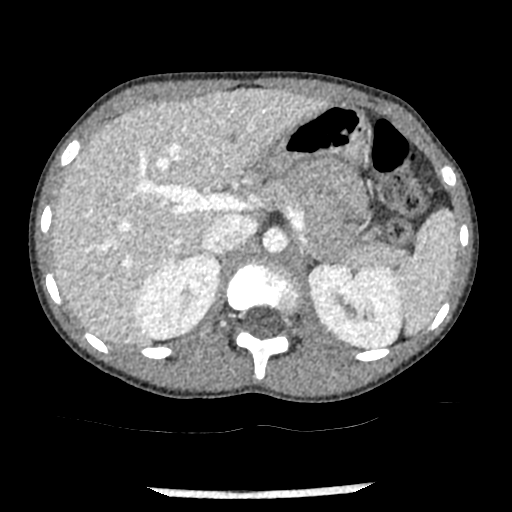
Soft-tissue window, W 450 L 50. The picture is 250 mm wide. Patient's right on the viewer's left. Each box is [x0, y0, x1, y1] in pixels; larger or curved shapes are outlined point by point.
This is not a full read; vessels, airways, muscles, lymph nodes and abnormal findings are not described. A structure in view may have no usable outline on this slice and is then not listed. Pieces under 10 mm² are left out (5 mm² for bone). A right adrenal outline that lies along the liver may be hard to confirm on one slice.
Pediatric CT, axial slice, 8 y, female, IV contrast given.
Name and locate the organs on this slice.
- Liver: outline 248,89 294,92 327,103 275,136 227,184 201,235 197,250 158,265 140,281 133,298 133,317 137,329 151,343 122,346 98,337 75,317 68,306 52,252 52,221 68,170 106,125 129,110
- Right kidney: outline 203,252 211,254 220,268 219,284 211,306 194,327 177,337 156,340 147,336 136,318 136,295 141,284 164,264
- Pancreas: outline 250,168 262,178 278,178 283,181 284,185 293,197 286,209 282,210 276,208 263,218 257,218 247,213 252,210 260,209 264,205 264,202 262,200 250,193 248,188 248,182 250,179 248,177 243,177 243,175; [343, 241, 407, 267]
- Spinal canal: [244, 306, 282, 339]
- Duodenum: [255, 154, 291, 176]
- Stomach: outline 331,105 357,108 365,117 365,148 363,159 358,166 335,153 308,157 293,157 283,151 261,154 283,132
- Small intestine: outline 330,155 338,156 359,170 368,201 367,217 357,228 363,243 339,264 320,261 312,253 305,230 306,212 292,206 294,194 283,179 294,162
- Left kidney: outline 323,265 344,266 350,270 379,266 389,269 397,277 403,289 404,309 399,333 391,344 373,349 354,347 340,341 326,329 314,308 308,287 310,272
- Large intestine: outline 381,117 398,128 414,147 416,160 412,166 413,171 432,199 429,212 414,219 413,238 406,246 395,245 388,238 386,222 395,214 378,197 369,160 374,124
- Spleen: outline 441,208 450,211 457,232 451,279 432,321 420,332 406,337 406,296 399,277 400,270 414,254 419,229 432,213
- Bones: [40, 206, 52, 232]; [45, 274, 60, 303]; [61, 140, 80, 165]; [85, 333, 107, 353]; [142, 347, 171, 359]; [227, 263, 297, 310]; outline 241,332 247,332 260,340 284,336 288,342 286,350 278,353 272,353 267,358 265,371 263,377 260,379 255,376 254,360 252,353 246,347 239,346 236,342 236,338; [356, 348, 388, 361]; [429, 303, 449, 329]; [441, 166, 455, 185]; [459, 225, 468, 246]
- Skin surface: outline 250,71 325,74 377,88 399,98 422,118 451,155 471,194 477,221 477,261 471,288 460,313 439,342 420,359 389,380 352,397 303,402 257,393 175,398 146,391 102,371 77,354 51,324 34,286 28,233 36,187 59,141 95,101 120,84 148,75